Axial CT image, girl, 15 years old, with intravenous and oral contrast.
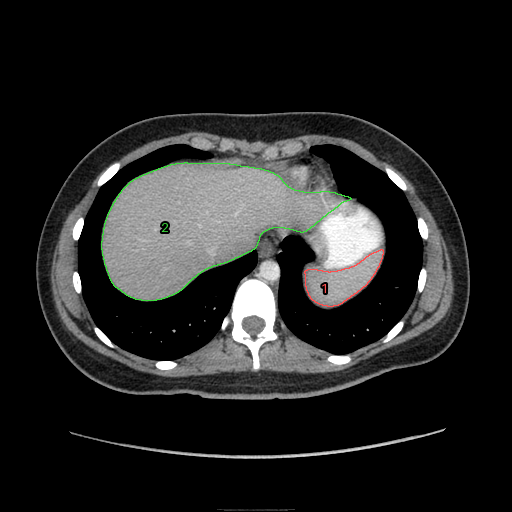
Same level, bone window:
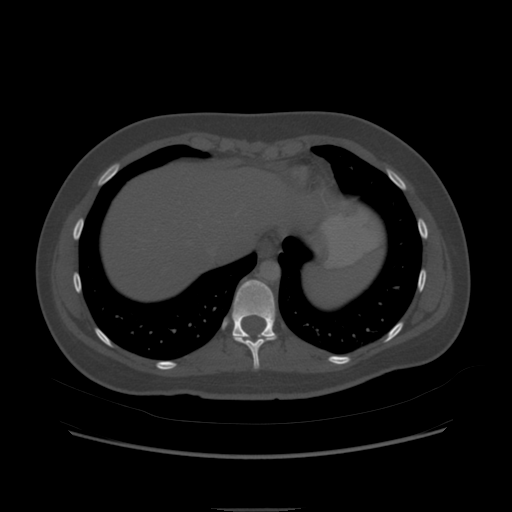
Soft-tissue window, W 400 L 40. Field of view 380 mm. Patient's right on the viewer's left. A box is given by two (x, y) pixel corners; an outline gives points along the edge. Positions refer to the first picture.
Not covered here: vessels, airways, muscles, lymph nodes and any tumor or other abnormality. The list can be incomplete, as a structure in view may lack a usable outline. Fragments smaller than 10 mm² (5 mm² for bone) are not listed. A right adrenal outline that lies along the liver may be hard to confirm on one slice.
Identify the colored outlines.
1: spleen
2: liver
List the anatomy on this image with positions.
Right lung: outline (175, 144) (195, 148) (207, 156) (179, 157) (135, 175) (115, 194) (107, 208) (99, 231) (99, 255) (110, 284) (131, 300) (160, 302) (176, 296) (209, 270) (253, 252) (257, 255) (257, 262) (237, 283) (229, 309) (206, 343) (174, 359) (151, 359) (124, 349) (96, 324) (82, 293) (78, 241) (100, 189) (125, 166); 67.9 cm²
Liver: outline (184, 162) (261, 168) (278, 175) (295, 190) (329, 191) (351, 199) (342, 202) (306, 231) (283, 227) (264, 231) (254, 249) (205, 269) (172, 295) (156, 300) (135, 299) (113, 285) (104, 264) (101, 241) (107, 214) (130, 181) (158, 168); 111.4 cm²
Spinal canal: outline (250, 316) (259, 317) (264, 321) (263, 328) (255, 334) (249, 333) (243, 328) (243, 319)
Esophagus: (256, 259)-(261, 271)
Left lung: outline (324, 144) (350, 151) (387, 176) (403, 193) (415, 217) (422, 247) (417, 286) (405, 312) (378, 339) (346, 353) (333, 353) (300, 338) (285, 323) (278, 307) (282, 275) (278, 255) (287, 236) (297, 237) (313, 253) (301, 267) (301, 288) (309, 302) (320, 310) (336, 310) (360, 295) (378, 275) (386, 258) (388, 238) (383, 220) (356, 195) (345, 195) (339, 189) (330, 164) (311, 150); 71.4 cm²
Spleen: outline (380, 249) (383, 250) (382, 258) (371, 279) (365, 286) (342, 303) (327, 306) (319, 304) (310, 298) (305, 286) (305, 270) (317, 269) (329, 272) (348, 268); 12.9 cm²
Stomach: outline (351, 202) (365, 206) (377, 216) (384, 231) (384, 239) (378, 247) (349, 265) (323, 269) (314, 259) (311, 246) (312, 232) (331, 214); 19.3 cm²
Bones: (72, 218)-(83, 239); (73, 273)-(80, 292); (95, 328)-(111, 346); outline (114, 164) (119, 165) (116, 172) (110, 178) (99, 185) (98, 180) (100, 177); (156, 361)-(175, 370); outline (248, 280) (259, 280) (263, 282) (273, 295) (275, 307) (272, 330) (276, 337) (272, 340) (264, 341) (258, 348) (259, 366) (257, 368) (253, 366) (251, 350) (244, 343) (236, 341) (232, 335) (234, 325) (232, 319) (234, 300) (241, 285) with a hole (254, 314) (263, 318) (266, 323) (258, 335) (258, 338) (252, 341) (248, 338) (249, 335) (242, 329) (241, 321) (244, 317); (328, 356)-(349, 364); (384, 322)-(402, 341); (386, 169)-(406, 189); (418, 218)-(428, 238); (418, 269)-(426, 291)
Skin surface: outline (204, 112) (345, 114) (386, 130) (414, 150) (443, 185) (465, 239) (469, 295) (463, 322) (450, 345) (424, 363) (387, 371) (329, 393) (289, 399) (216, 399) (189, 393) (126, 393) (102, 385) (81, 372) (53, 337) (38, 296) (36, 258) (50, 208) (76, 165) (112, 134) (149, 118)